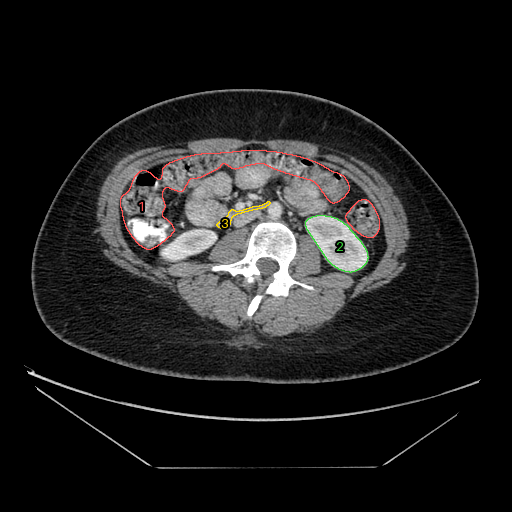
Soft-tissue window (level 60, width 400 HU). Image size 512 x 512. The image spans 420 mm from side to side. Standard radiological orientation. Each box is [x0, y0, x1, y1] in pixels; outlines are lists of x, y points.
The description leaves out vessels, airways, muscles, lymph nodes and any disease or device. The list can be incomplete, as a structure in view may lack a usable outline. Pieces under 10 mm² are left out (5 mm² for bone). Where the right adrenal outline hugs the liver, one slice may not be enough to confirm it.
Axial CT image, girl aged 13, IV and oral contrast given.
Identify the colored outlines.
1: large intestine
2: left kidney
3: duodenum
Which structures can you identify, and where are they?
Duodenum at outline 267,201 269,201 270,203 265,207 245,211 234,215 231,218 230,224 227,228 220,228 216,225 228,214 228,212 231,209 238,211 252,206 261,205. Small intestine: outline 218,172 225,172 231,177 231,192 217,198 226,206 227,212 210,226 194,225 186,217 184,209 186,196 191,189 188,185 193,179 206,178; outline 256,164 263,164 269,167 276,173 276,175 261,186 246,189 238,187 235,183 235,171; outline 293,177 301,178 314,183 327,202 327,208 322,211 304,215 298,213 285,198 283,193 285,185. Large intestine: outline 241,150 276,151 307,158 343,175 349,190 343,198 332,203 309,179 263,163 235,169 223,163 201,177 191,178 182,191 166,187 162,192 165,204 162,215 172,224 174,231 151,249 135,241 125,226 120,198 139,171 146,170 159,179 162,168 174,160 194,154; outline 361,199 366,199 372,204 379,218 379,229 373,237 366,237 358,233 352,228 345,218 345,215 350,208 358,200. The right kidney is at outline 197,228 206,229 214,232 217,236 216,240 205,249 178,260 169,260 162,256 161,251 165,245 179,235. Left kidney: outline 316,215 337,218 346,224 361,241 368,256 366,263 361,268 351,272 344,271 335,267 326,259 305,226 305,221. Skeleton at outline 264,222 283,224 293,234 296,251 288,265 288,273 294,281 310,286 312,289 301,285 294,287 292,284 285,296 275,296 268,293 267,288 274,280 273,275 279,270 279,264 275,259 267,256 257,259 255,263 259,274 253,274 251,276 253,279 249,282 241,273 233,275 226,270 214,270 212,268 217,265 232,264 243,259 253,231 259,224; outline 257,295 260,297 260,301 257,308 250,316 247,314 248,307 251,301. Outer skin contour: outline 229,88 287,90 341,104 387,131 425,169 463,222 477,265 479,293 475,314 465,333 455,343 428,359 373,377 337,383 281,385 257,381 190,381 143,373 74,349 49,330 38,313 32,294 32,255 48,209 73,166 103,132 127,116 171,98.